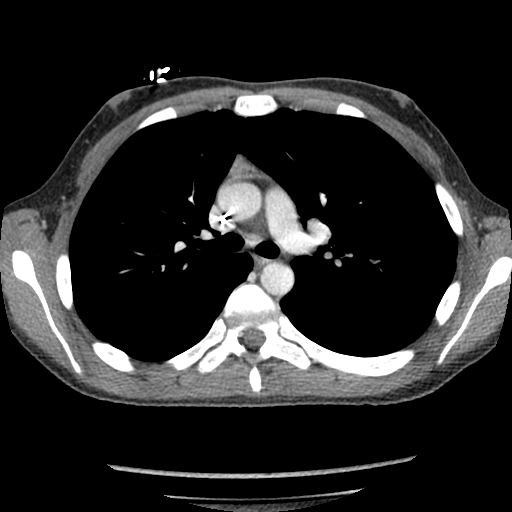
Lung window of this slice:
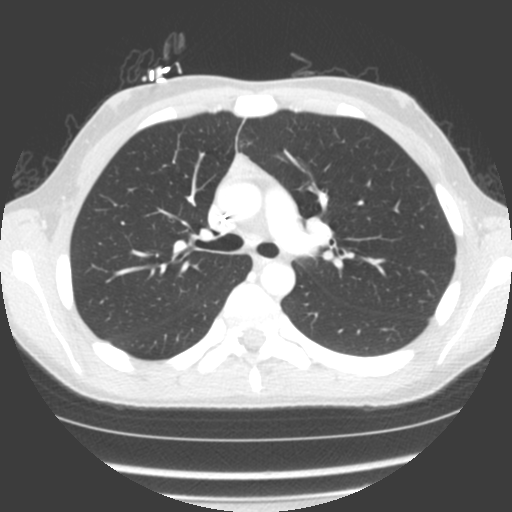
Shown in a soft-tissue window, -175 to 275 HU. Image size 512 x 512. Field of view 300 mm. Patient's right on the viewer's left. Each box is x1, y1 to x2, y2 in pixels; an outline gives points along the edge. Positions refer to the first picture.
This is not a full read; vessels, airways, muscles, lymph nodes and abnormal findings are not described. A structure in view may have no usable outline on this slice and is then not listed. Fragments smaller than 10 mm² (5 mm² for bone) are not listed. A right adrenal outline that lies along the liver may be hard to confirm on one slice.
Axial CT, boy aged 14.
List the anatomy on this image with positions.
| Organ or tissue | Where |
|---|---|
| Right lung | outline [220, 110, 228, 110, 239, 117, 233, 132, 235, 156, 215, 190, 207, 212, 208, 226, 197, 234, 193, 233, 188, 243, 182, 239, 176, 241, 173, 254, 175, 256, 184, 250, 193, 240, 213, 240, 217, 233, 225, 251, 250, 256, 251, 269, 231, 290, 207, 332, 196, 343, 168, 359, 138, 359, 97, 337, 78, 313, 70, 266, 72, 228, 94, 182, 130, 137, 159, 122] with a hole [192, 182, 196, 187, 193, 204, 187, 200] |
| Spinal canal | x1=239 y1=328 x2=266 y2=350 |
| Left lung | outline [282, 109, 348, 116, 370, 122, 409, 155, 433, 187, 455, 237, 455, 267, 426, 327, 412, 341, 394, 351, 380, 355, 335, 351, 305, 335, 282, 310, 280, 303, 296, 282, 293, 260, 314, 257, 320, 249, 328, 247, 322, 257, 340, 268, 344, 258, 354, 256, 345, 250, 342, 255, 335, 256, 332, 249, 336, 244, 330, 244, 330, 227, 316, 216, 304, 221, 292, 196, 246, 154, 246, 120] with a hole [317, 190, 328, 196, 324, 208, 317, 200] with a hole [368, 257, 381, 259, 379, 265, 384, 272, 371, 264, 366, 259] |
| Esophagus | x1=256 y1=258 x2=268 y2=268 |
| Bones | outline [16, 250, 23, 251, 29, 256, 33, 265, 35, 277, 41, 288, 54, 325, 67, 344, 74, 361, 79, 367, 79, 372, 75, 370, 67, 352, 49, 324, 42, 303, 37, 294, 27, 282, 17, 278, 14, 274, 12, 266, 12, 254]; x1=56 y1=257 x2=71 y2=307; outline [96, 343, 108, 344, 123, 352, 126, 355, 127, 361, 132, 368, 128, 371, 122, 371, 106, 363, 96, 353, 94, 349, 94, 344]; outline [167, 108, 172, 108, 174, 110, 174, 117, 162, 119, 141, 126, 142, 122, 149, 116]; outline [219, 319, 222, 320, 226, 328, 221, 340, 211, 345, 193, 363, 183, 369, 178, 369, 170, 360, 201, 342, 208, 335, 214, 323]; outline [244, 324, 245, 325, 238, 332, 237, 336, 237, 341, 240, 345, 243, 346, 244, 350, 239, 354, 229, 351, 224, 359, 212, 370, 201, 371, 199, 369, 200, 362, 209, 352, 216, 349, 222, 344, 228, 330, 235, 329, 238, 326, 242, 326]; x1=225 y1=284 x2=276 y2=316; x1=236 y1=95 x2=275 y2=115; x1=249 y1=368 x2=261 y2=391; outline [281, 315, 307, 339, 332, 352, 359, 358, 372, 358, 410, 351, 412, 356, 396, 370, 377, 376, 344, 372, 314, 359, 305, 350, 303, 351, 310, 363, 304, 369, 274, 355, 265, 358, 262, 356, 260, 348, 266, 340, 266, 336, 258, 326, 268, 321, 277, 321] with a hole [282, 336, 297, 341, 303, 348, 285, 341]; x1=337 y1=103 x2=362 y2=116; outline [438, 185, 441, 186, 448, 193, 459, 212, 462, 223, 461, 233, 456, 232, 448, 220, 438, 197, 436, 189]; outline [455, 283, 457, 283, 459, 286, 459, 294, 457, 301, 448, 318, 441, 324, 436, 315, 437, 308, 447, 289]; outline [502, 257, 510, 258, 510, 270, 507, 279, 504, 282, 490, 288, 483, 295, 476, 305, 465, 328, 447, 351, 442, 360, 439, 362, 438, 361, 440, 355, 444, 348, 457, 333, 475, 297, 483, 287, 490, 268, 495, 261] |
| Skin surface | outline [184, 76, 213, 76, 253, 82, 336, 77, 391, 88, 409, 97, 442, 133, 475, 185, 510, 215, 510, 300, 490, 350, 431, 393, 386, 405, 130, 405, 84, 395, 44, 367, 14, 335, 1, 299, 1, 214, 49, 177, 81, 130, 110, 98, 143, 84, 167, 86] |